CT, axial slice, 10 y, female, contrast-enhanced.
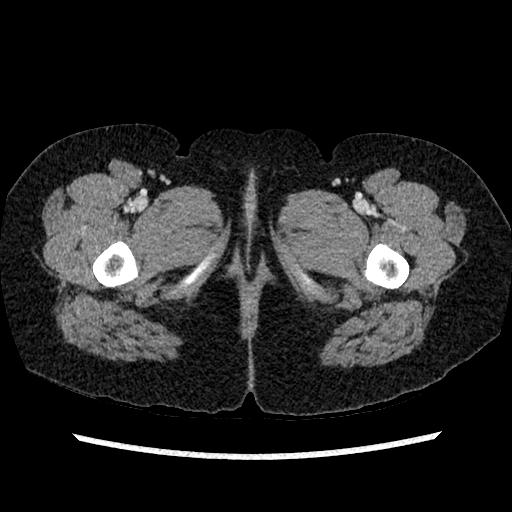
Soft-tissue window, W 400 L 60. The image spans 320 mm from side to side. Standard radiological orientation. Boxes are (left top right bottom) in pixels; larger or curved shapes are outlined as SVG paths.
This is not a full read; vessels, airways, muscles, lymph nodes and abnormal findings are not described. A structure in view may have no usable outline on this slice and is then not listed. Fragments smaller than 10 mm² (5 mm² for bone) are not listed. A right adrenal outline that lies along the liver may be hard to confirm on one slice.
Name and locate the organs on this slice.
The right proximal femur is at (92 241 137 287). Left proximal femur: (364 243 409 288). The other bones are at outline M203 262H207L205 267L197 274L191 282L186 283L185 280Z. The outer skin contour is at outline M133 123L162 128L182 144H189L202 134L220 128L251 132L286 128L302 133L326 152L352 136L374 132L410 136L445 148L475 172L510 222V297L497 333L475 354L423 389L376 405L319 415L273 414L250 401L220 413L135 407L83 395L38 377L22 358L1 297V214L6 200L25 169L58 140L91 128Z.